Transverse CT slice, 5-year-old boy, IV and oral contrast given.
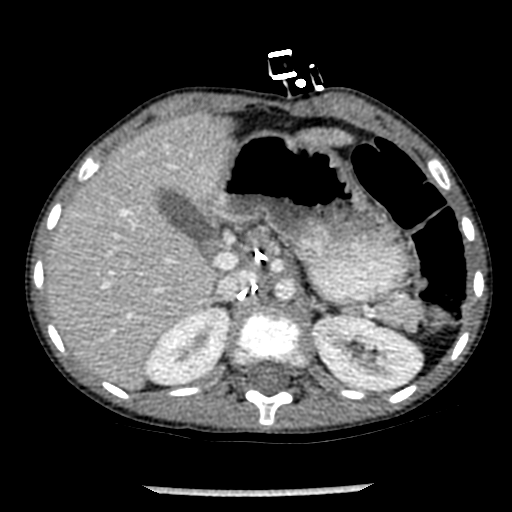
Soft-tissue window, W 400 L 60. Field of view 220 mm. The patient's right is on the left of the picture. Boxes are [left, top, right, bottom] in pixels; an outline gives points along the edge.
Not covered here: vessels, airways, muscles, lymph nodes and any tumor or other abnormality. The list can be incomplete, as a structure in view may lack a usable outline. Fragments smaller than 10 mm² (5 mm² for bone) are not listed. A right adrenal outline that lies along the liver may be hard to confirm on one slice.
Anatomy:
- Spinal canal: outline 265,362 276,362 281,364 289,372 289,380 287,384 275,393 267,394 261,392 256,388 252,381 252,371 254,367 258,364
- Liver: outline 200,112 225,116 236,125 235,139 219,185 205,205 181,187 165,182 152,188 151,198 160,216 195,245 213,270 213,285 205,305 182,315 155,337 143,364 143,385 138,389 125,387 83,363 61,333 47,289 52,243 71,202 96,176 111,153 154,128; outline 314,127 337,128 352,134 355,137 355,140 349,144 331,145 302,139 297,135 297,133 301,130
- Gallbladder: outline 159,186 173,186 194,201 215,224 217,228 215,237 205,242 199,242 176,227 161,212 156,204 154,190
- Spleen: [425, 309, 447, 324]
- Stomach: outline 254,131 287,134 325,148 343,161 361,190 407,240 415,266 410,289 357,304 324,299 314,287 295,248 269,221 266,212 238,220 212,209 212,202 227,178 237,141
- Pancreas: outline 396,294 407,294 414,297 421,304 421,311 416,329 414,331 402,329 369,317 349,314 342,310 344,308 363,307 388,302
- Large intestine: outline 375,134 383,134 400,144 444,194 457,214 465,240 468,272 467,302 460,321 453,321 444,307 430,306 416,294 414,287 419,261 409,236 362,187 348,166 348,150 361,139
- Left adrenal gland: [311, 293, 329, 315]
- Right kidney: outline 211,308 221,308 228,312 225,341 216,363 201,376 186,383 164,384 152,380 146,369 152,351 161,337 179,322
- Left kidney: outline 332,316 361,318 403,335 420,349 423,356 421,367 409,380 392,389 372,390 349,385 329,368 314,343 316,324
- Bones: [33, 261, 43, 287]; [47, 204, 60, 229]; [48, 325, 64, 351]; [79, 158, 98, 179]; [103, 382, 128, 398]; [170, 387, 198, 396]; outline 260,313 275,321 284,318 292,324 295,324 298,330 295,341 296,346 289,356 286,357 287,355 285,354 283,359 271,355 267,357 251,356 245,362 239,362 236,359 235,353 241,347 238,343 240,340 240,328 250,317 254,314 259,315; outline 249,390 255,390 266,397 274,396 280,392 287,392 292,397 292,399 289,403 283,403 276,408 273,415 272,423 268,425 263,424 259,421 259,408 253,402 249,401 246,398 245,395; [342, 390, 363, 398]; [389, 385, 415, 402]; [428, 160, 449, 189]; [451, 333, 467, 359]; [462, 217, 474, 240]; [473, 271, 483, 296]
- Skin surface: outline 194,86 264,90 289,96 322,91 330,86 350,88 379,100 403,116 445,156 465,187 481,223 491,262 492,293 489,316 475,349 458,373 434,396 393,419 336,432 287,436 214,434 157,427 118,415 84,395 53,364 35,333 25,294 28,245 47,197 80,153 119,119 154,96